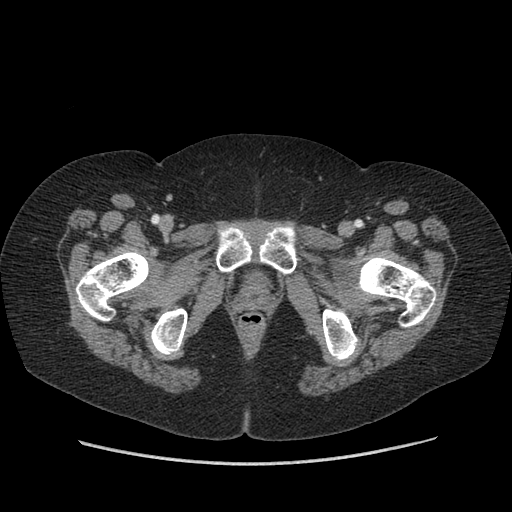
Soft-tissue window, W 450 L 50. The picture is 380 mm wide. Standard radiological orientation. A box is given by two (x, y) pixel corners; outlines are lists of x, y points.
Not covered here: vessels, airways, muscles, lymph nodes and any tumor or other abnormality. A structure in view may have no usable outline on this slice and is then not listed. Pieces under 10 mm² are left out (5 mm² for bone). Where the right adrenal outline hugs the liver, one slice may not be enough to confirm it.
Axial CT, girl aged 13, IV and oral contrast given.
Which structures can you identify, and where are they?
[{"structure": "right proximal femur", "location": ["outline (128, 253) (139, 254) (145, 259) (147, 275) (139, 284) (116, 293) (108, 300) (108, 304) (115, 310) (115, 315) (111, 320) (98, 319) (84, 308) (78, 297) (76, 287) (83, 275) (93, 267)"]},
{"structure": "rectum", "location": ["outline (247, 309) (259, 310) (264, 313) (266, 317) (265, 333) (254, 355) (247, 355) (244, 352) (244, 345) (238, 336) (235, 326) (235, 319) (237, 314)"]},
{"structure": "urinary bladder", "location": ["outline (254, 269) (262, 270) (268, 276) (271, 282) (271, 290) (268, 296) (264, 299) (259, 301) (248, 301) (241, 294) (240, 281) (247, 272)"]},
{"structure": "left proximal femur", "location": ["outline (376, 258) (389, 260) (420, 274) (435, 289) (435, 299) (425, 316) (418, 323) (409, 327) (401, 327) (398, 319) (407, 309) (407, 303) (397, 297) (370, 293) (361, 287) (360, 273) (363, 265)"]},
{"structure": "other bones", "location": ["outline (179, 308) (183, 309) (187, 314) (186, 328) (181, 339) (181, 343) (177, 349) (169, 353) (162, 353) (154, 345) (151, 333) (158, 320) (164, 313)", "outline (230, 228) (236, 228) (242, 233) (242, 236) (250, 246) (251, 253) (248, 261) (243, 262) (229, 271) (222, 271) (216, 263) (216, 257) (222, 243) (221, 233)", "outline (278, 228) (290, 228) (293, 232) (293, 235) (291, 237) (291, 243) (295, 253) (296, 264) (293, 270) (288, 273) (284, 273) (271, 264) (260, 259) (260, 247) (265, 242) (268, 234) (274, 229)", "outline (326, 309) (335, 312) (342, 312) (349, 320) (351, 330) (357, 340) (355, 342) (354, 350) (347, 357) (339, 359) (335, 355) (333, 355) (328, 349) (323, 332) (322, 321) (322, 314)"]},
{"structure": "outer skin contour", "location": ["outline (229, 134) (302, 138) (327, 146) (363, 167) (385, 161) (416, 164) (446, 174) (474, 193) (494, 217) (511, 249) (509, 297) (487, 360) (470, 374) (429, 391) (387, 417) (341, 433) (293, 441) (262, 441) (249, 437) (195, 439) (174, 435) (95, 407) (36, 377) (26, 366) (14, 338) (2, 297) (0, 271) (1, 243) (31, 193) (52, 173) (86, 156) (131, 150) (154, 158) (165, 158) (202, 140)"]}]